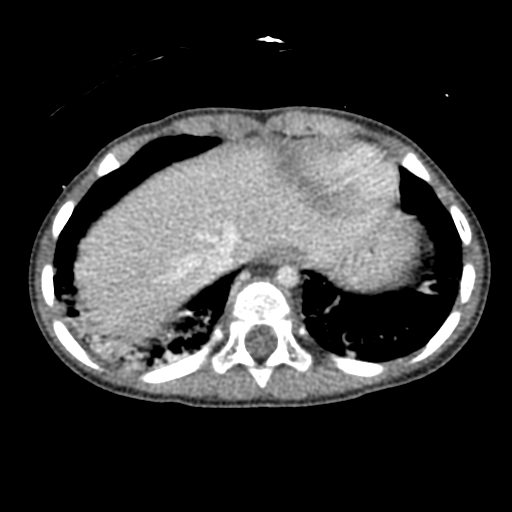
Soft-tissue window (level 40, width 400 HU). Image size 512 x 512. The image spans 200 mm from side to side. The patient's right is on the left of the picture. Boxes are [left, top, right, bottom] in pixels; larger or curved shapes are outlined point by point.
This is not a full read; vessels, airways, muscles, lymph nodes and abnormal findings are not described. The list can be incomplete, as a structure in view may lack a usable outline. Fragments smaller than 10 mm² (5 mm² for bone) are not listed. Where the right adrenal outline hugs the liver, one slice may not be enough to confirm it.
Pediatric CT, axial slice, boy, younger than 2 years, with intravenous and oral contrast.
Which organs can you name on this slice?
Right lung, liver, spinal canal, esophagus, heart, left lung and stomach.
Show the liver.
Outline 248,140 271,144 297,185 318,205 344,214 388,214 407,225 416,239 408,266 395,280 377,289 367,290 346,283 344,280 374,254 376,238 372,230 329,262 288,247 275,246 200,284 166,321 153,329 129,338 104,333 96,325 76,278 78,256 89,232 107,211 155,174 218,146.
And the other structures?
Right lung: outline 181,135 215,138 217,142 203,151 173,160 153,171 102,209 75,245 71,286 57,293 54,286 57,271 54,261 58,240 75,208 90,188 99,179 123,166 150,142; outline 223,278 229,278 229,289 223,308 218,316 214,317 213,311 208,307 193,307 192,305 194,301 205,289 211,287
Spinal canal: [245, 325, 276, 358]
Esophagus: [264, 249, 290, 265]
Heart: outline 312,138 353,139 385,150 392,158 398,176 396,193 388,206 378,214 365,210 341,211 312,198 300,185 277,146 278,142
Left lung: outline 402,169 430,187 449,214 459,237 461,273 457,278 453,303 426,342 403,355 384,360 367,359 345,333 337,348 325,347 309,331 303,312 304,285 312,274 320,276 324,284 328,283 338,291 325,307 325,313 339,304 343,294 381,297 411,290 431,296 437,292 435,287 440,277 435,271 436,245 419,217 402,206
Stomach: outline 370,232 373,234 374,238 374,247 371,254 352,272 346,275 340,274 333,266 332,260
Skeleton: [41, 265, 53, 305]; [52, 201, 73, 236]; outline 56,321 60,322 65,327 70,335 84,351 88,359 97,366 96,368 87,365 79,360 65,347 56,335 54,330 54,323; [98, 154, 119, 175]; outline 206,346 208,350 204,356 204,359 195,370 180,377 164,382 152,383 145,381 143,379 143,377 146,374 162,366 166,366 176,362 176,359 169,359 169,353 169,357 171,359 175,356 178,359 181,359 199,352; outline 255,282 267,282 281,293 289,309 283,318 291,323 290,332 297,345 310,357 310,363 305,370 299,370 285,362 267,365 269,357 278,346 278,337 271,325 253,324 244,335 244,347 253,361 253,368 269,368 271,371 263,386 251,373 251,367 244,363 233,363 220,373 215,370 212,362 227,344 231,324 239,319 234,314 238,294; [335, 358, 382, 376]; [402, 153, 429, 179]; outline 454,312 459,313 459,319 451,333 430,354 421,359 413,361 426,348 430,340 444,324 449,316; [451, 206, 470, 243]; [461, 264, 474, 302]
Outer skin contour: outline 282,106 344,110 397,130 429,157 468,206 487,246 489,285 479,320 461,348 441,366 412,381 344,401 302,407 211,408 140,400 98,387 70,369 50,347 38,326 29,285 34,244 63,192 107,145 138,128 198,108